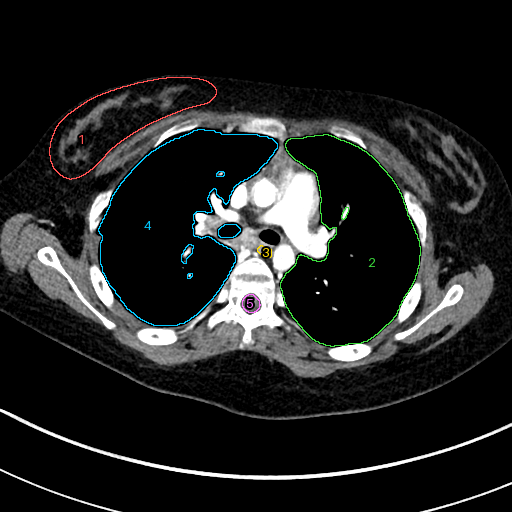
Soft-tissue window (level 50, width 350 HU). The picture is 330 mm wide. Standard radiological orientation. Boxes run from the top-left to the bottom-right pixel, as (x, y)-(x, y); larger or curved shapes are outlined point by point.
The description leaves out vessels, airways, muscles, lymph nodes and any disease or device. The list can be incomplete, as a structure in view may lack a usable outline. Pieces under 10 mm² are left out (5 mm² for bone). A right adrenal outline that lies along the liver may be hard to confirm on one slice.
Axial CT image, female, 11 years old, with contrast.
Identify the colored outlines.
1: right breast
2: left lung
3: esophagus
4: right lung
5: vertebral canal
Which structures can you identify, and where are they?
Right breast: outline (166, 77) (206, 80) (215, 87) (216, 94) (207, 103) (183, 109) (134, 132) (79, 177) (63, 177) (53, 168) (49, 155) (50, 141) (56, 126) (68, 113) (110, 90)
Right lung: outline (197, 129) (267, 136) (277, 143) (277, 148) (256, 173) (233, 188) (226, 204) (214, 188) (207, 198) (212, 211) (197, 211) (193, 215) (195, 236) (209, 236) (230, 248) (235, 255) (235, 262) (219, 290) (184, 323) (153, 325) (127, 309) (106, 280) (100, 264) (102, 236) (98, 228) (112, 195) (131, 170) (159, 146) with a hole (189, 244) (193, 246) (192, 252) (184, 263) (181, 255); (218, 224)-(240, 237)
Vertebral canal: (242, 294)-(260, 312)
Esophagus: (257, 245)-(271, 257)
Thymus: (272, 150)-(289, 165)
Left lung: outline (323, 134) (358, 146) (379, 163) (399, 189) (419, 240) (417, 273) (396, 315) (377, 334) (361, 343) (330, 346) (312, 339) (292, 317) (280, 288) (282, 278) (295, 264) (298, 255) (323, 260) (328, 252) (328, 242) (336, 233) (335, 227) (329, 229) (321, 222) (316, 174) (295, 160) (285, 147) (290, 138)
Left breast: outline (393, 110) (409, 110) (441, 118) (483, 147) (496, 175) (495, 198) (485, 215) (470, 222) (451, 221) (443, 215) (420, 170) (373, 127) (380, 116)
Bone: outline (48, 246) (55, 252) (59, 263) (75, 284) (85, 300) (96, 311) (110, 321) (114, 325) (112, 327) (106, 326) (78, 297) (68, 279) (60, 271) (40, 261) (37, 256) (38, 251); outline (108, 192) (110, 192) (110, 194) (107, 204) (94, 220) (97, 222) (97, 224) (95, 227) (91, 229) (89, 217) (92, 206) (100, 195) (107, 194); outline (94, 266) (103, 276) (111, 292) (112, 301) (109, 305) (105, 304) (100, 299) (93, 286) (90, 270); (138, 328)-(176, 345); outline (187, 118) (193, 121) (193, 127) (169, 135) (160, 142) (157, 142) (165, 132); outline (252, 258) (261, 260) (271, 272) (271, 279) (274, 284) (272, 309) (281, 320) (281, 323) (272, 327) (262, 324) (252, 328) (250, 330) (251, 338) (245, 342) (243, 340) (245, 329) (239, 322) (234, 322) (232, 319) (222, 320) (210, 326) (209, 321) (211, 317) (229, 303) (227, 298) (218, 301) (218, 297) (222, 290) (226, 290) (228, 293) (230, 291) (231, 276) (236, 267) with a hole (250, 292) (258, 296) (262, 305) (253, 314) (247, 314) (239, 305) (242, 297); (249, 119)-(285, 136); (277, 294)-(283, 305); (329, 344)-(369, 361); outline (337, 126) (350, 131) (361, 141) (364, 146) (351, 139) (335, 135) (332, 132) (332, 130); outline (455, 284) (458, 284) (463, 291) (461, 297) (454, 304) (447, 305) (433, 313) (415, 330) (405, 337) (401, 339) (396, 338) (396, 334) (412, 328) (432, 312) (441, 303) (449, 289); outline (415, 284) (419, 285) (419, 299) (411, 313) (406, 318) (400, 320) (399, 314) (401, 306) (406, 296); outline (406, 194) (408, 194) (408, 200) (412, 204) (415, 204) (425, 217) (425, 237) (423, 241) (422, 234) (408, 210) (405, 199)
Body surface (skin): outline (165, 74) (207, 74) (372, 92) (427, 108) (470, 134) (488, 150) (510, 182) (510, 342) (448, 383) (393, 405) (340, 415) (260, 419) (150, 389) (1, 313) (1, 177) (26, 157) (55, 120) (81, 100) (112, 86)